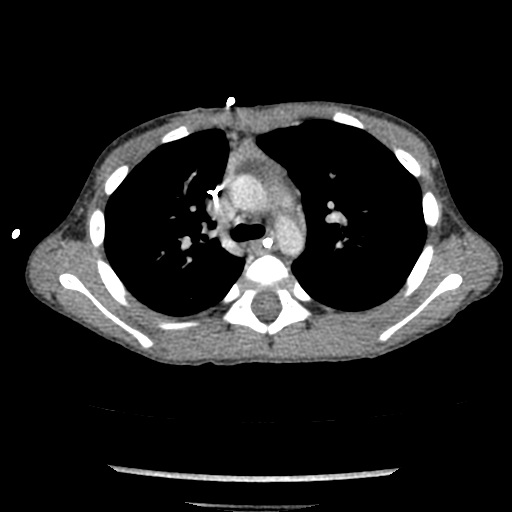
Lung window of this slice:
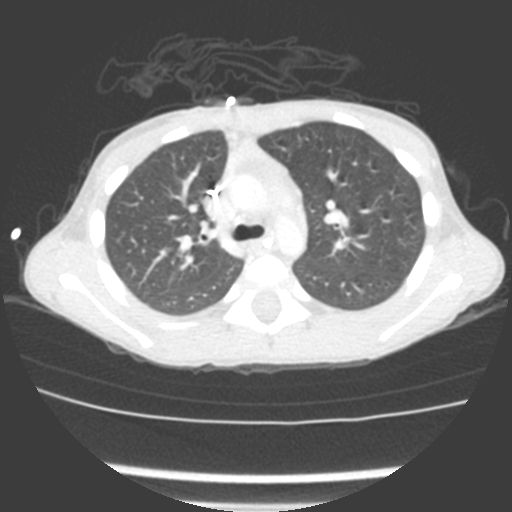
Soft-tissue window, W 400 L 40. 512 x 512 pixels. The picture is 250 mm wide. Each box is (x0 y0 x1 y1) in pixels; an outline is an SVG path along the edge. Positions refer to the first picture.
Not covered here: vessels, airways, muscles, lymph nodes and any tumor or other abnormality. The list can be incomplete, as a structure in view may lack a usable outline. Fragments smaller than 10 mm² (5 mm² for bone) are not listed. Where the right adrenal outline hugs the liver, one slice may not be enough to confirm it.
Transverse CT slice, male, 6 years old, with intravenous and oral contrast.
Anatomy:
[{"structure": "right lung", "location": ["outline M205 130L223 133L227 141V160L221 178L212 189L205 191L203 207L212 224L207 221L200 223L199 232L206 238H200L198 242L206 244L215 239L226 252L240 258L243 267L216 303L186 315H170L142 302L114 270L104 244L106 206L127 176L154 150Z with a hole M196 167L198 173L185 198L178 199L176 196L181 194L182 182Z with a hole M182 235H189L193 241L185 252L179 249L177 240Z"]},
{"structure": "heart", "location": ["outline M248 164H258L274 173L288 186L289 207L286 213L275 222L266 224L261 221L221 220L214 217L211 212L210 199L213 190Z"]},
{"structure": "thymus", "location": ["outline M247 136H250L256 142L262 153L267 158L280 167L282 172L281 175L264 164L249 159L242 161L236 167L232 174H226L232 153Z"]},
{"structure": "spinal canal", "location": ["(252 289 281 322)"]},
{"structure": "left lung", "location": ["outline M312 120L344 124L372 136L415 179L421 192V213L425 225L421 250L400 287L384 301L365 309H340L315 299L292 271L294 261L306 248L308 236L302 193L288 170L261 148L257 140L274 130Z with a hole M329 199L348 218L346 228L340 229L336 224H327L323 220L328 212L325 203Z with a hole M344 236L349 238L346 245L334 251L333 245Z"]},
{"structure": "esophagus", "location": ["(260 235 276 250)"]},
{"structure": "bones", "location": ["outline M64 273H68L75 276L104 308L127 326L144 335L151 342V344L146 347L144 346L132 333L108 317L85 294L78 290L65 288L59 280V277Z", "(90 211 104 245)", "outline M99 262L106 264L113 271L121 283L123 289V303L114 298L102 281L98 269Z", "(105 166 127 193)", "(163 126 187 141)", "(168 322 193 328)", "outline M247 290L254 291L250 303V309L257 319L265 326L264 331H258L246 325L232 323L225 319V316L232 306Z", "(226 284 239 300)", "(246 255 287 283)", "outline M284 289L288 292L291 298L308 313L303 319L289 323L275 332H270L269 327L276 320L282 310V304L278 291Z", "(293 283 308 300)", "(334 113 362 127)", "outline M451 273L458 274L462 279V281L457 287L438 294L430 300L418 313L395 330L387 338L384 340L380 338V336L385 331L416 310L431 295L439 284Z", "(396 150 420 175)", "outline M428 247H430L432 250V257L425 275L419 285L410 293H408L407 292L410 286L408 278L419 257Z", "(423 193 438 224)"]},
{"structure": "skin surface", "location": ["outline M280 102L354 104L396 116L416 128L433 147L460 212L499 256L501 274L493 289L442 327L382 355L349 361L239 365H172L155 361L61 315L32 292L26 279L30 255L68 213L94 163L111 142L135 126L173 112L220 104Z"]}]